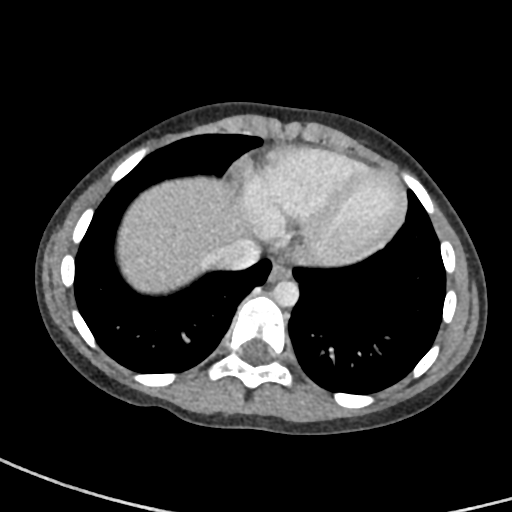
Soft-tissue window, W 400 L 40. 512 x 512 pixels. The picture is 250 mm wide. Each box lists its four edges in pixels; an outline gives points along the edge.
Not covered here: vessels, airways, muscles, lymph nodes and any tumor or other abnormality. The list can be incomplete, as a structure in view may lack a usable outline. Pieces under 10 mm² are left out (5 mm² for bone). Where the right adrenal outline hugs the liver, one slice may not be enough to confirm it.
Pediatric CT, axial slice, 5-year-old female, contrast given.
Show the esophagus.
At left=270, top=265, right=290, bottom=281.
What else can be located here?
- Right lung: outline (205, 134) (254, 136) (260, 144) (237, 156) (221, 173) (197, 171) (164, 177) (137, 191) (115, 223) (111, 238) (113, 267) (133, 293) (166, 302) (193, 294) (218, 274) (243, 272) (264, 260) (268, 261) (270, 269) (265, 280) (253, 286) (239, 300) (225, 332) (200, 361) (180, 371) (144, 373) (117, 361) (96, 340) (76, 300) (76, 257) (96, 211) (125, 176) (153, 152) (179, 140) with a hole (182, 329) (192, 339) (186, 346) (179, 336)
- Liver: outline (192, 177) (220, 180) (228, 185) (233, 204) (249, 235) (211, 251) (204, 258) (200, 272) (187, 283) (162, 292) (141, 291) (125, 278) (119, 265) (118, 237) (123, 219) (133, 202) (149, 188)
- Heart: outline (288, 144) (311, 145) (347, 154) (375, 164) (395, 176) (405, 192) (406, 210) (401, 223) (387, 240) (367, 255) (337, 265) (285, 261) (266, 249) (251, 233) (234, 202) (231, 173) (246, 156) (264, 148)
- Vertebral canal: outline (252, 341) (260, 341) (267, 346) (268, 356) (262, 363) (253, 364) (245, 358) (245, 347) (248, 343)
- Left lung: outline (410, 192) (431, 223) (445, 274) (445, 294) (435, 336) (417, 362) (402, 377) (382, 389) (351, 393) (323, 387) (300, 364) (290, 336) (292, 311) (300, 299) (300, 282) (295, 277) (295, 270) (329, 275) (361, 264) (383, 250) (406, 222) with a hole (374, 342) (384, 353) (381, 357) (375, 353) (372, 357) (368, 355) with a hole (328, 345) (336, 349) (333, 374) (327, 356) (317, 356) (320, 348)
- Bone: left=61, top=255, right=73, bottom=285; left=72, top=311, right=94, bottom=346; left=73, top=209, right=92, bottom=242; left=112, top=150, right=145, bottom=180; left=135, top=374, right=174, bottom=386; outline (232, 353) (252, 367) (268, 365) (276, 362) (288, 371) (290, 382) (288, 384) (283, 384) (276, 381) (264, 381) (254, 387) (251, 387) (246, 385) (235, 375) (223, 375) (216, 379) (212, 379) (210, 377) (210, 371) (214, 365); outline (262, 296) (271, 300) (282, 315) (284, 342) (281, 351) (277, 353) (260, 336) (254, 336) (246, 340) (236, 349) (233, 349) (230, 346) (232, 332) (240, 310) (249, 300); outline (338, 393) (367, 396) (372, 400) (367, 405) (358, 408) (349, 408) (340, 405) (336, 401) (335, 395); left=404, top=175, right=433, bottom=212; left=414, top=346, right=438, bottom=376; left=441, top=242, right=455, bottom=272; left=443, top=291, right=456, bottom=322
- Body surface (skin): outline (238, 101) (326, 111) (370, 126) (397, 143) (419, 163) (461, 220) (475, 248) (485, 280) (485, 330) (467, 370) (447, 393) (427, 408) (394, 423) (344, 433) (299, 435) (209, 427) (186, 421) (162, 409) (129, 403) (110, 395) (86, 379) (52, 340) (38, 306) (35, 265) (42, 235) (61, 202) (96, 165) (151, 127) (193, 108)